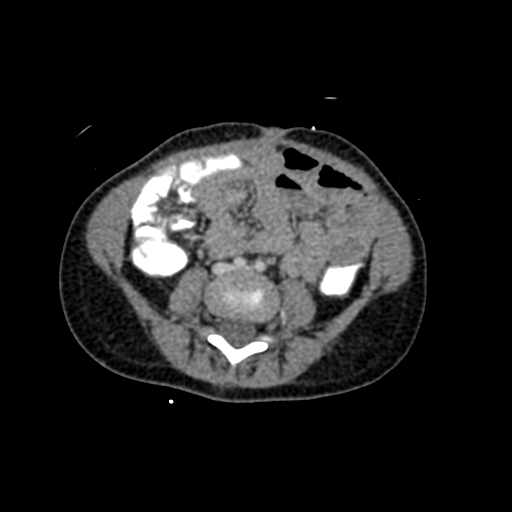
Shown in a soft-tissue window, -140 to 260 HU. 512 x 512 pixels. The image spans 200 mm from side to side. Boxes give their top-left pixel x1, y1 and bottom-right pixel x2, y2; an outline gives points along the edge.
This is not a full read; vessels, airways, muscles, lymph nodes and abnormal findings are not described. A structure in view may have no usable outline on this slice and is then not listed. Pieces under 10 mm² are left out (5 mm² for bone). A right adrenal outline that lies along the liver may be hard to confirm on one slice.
CT, axial slice, boy, younger than 2 years, IV and bladder contrast given.
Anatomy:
Small intestine: outline [265, 143, 288, 144, 322, 158, 351, 174, 377, 198, 377, 231, 365, 261, 329, 262, 323, 267, 317, 282, 311, 284, 293, 277, 280, 277, 278, 263, 281, 257, 276, 253, 212, 259, 203, 240, 211, 222, 202, 213, 197, 224, 175, 233, 150, 221, 132, 226, 130, 210, 134, 200, 158, 168, 188, 158]
Large intestine: outline [146, 223, 161, 226, 169, 238, 187, 253, 187, 262, 176, 273, 168, 277, 156, 277, 142, 271, 135, 264, 131, 255, 132, 234, 138, 225]; outline [357, 262, 363, 262, 365, 265, 361, 267, 355, 274, 350, 290, 344, 297, 328, 297, 322, 295, 318, 291, 318, 284, 324, 273, 326, 266, 329, 264, 346, 266]
Skeleton: outline [210, 334, 217, 334, 221, 336, 233, 348, 237, 350, 243, 348, 254, 341, 264, 341, 267, 344, 267, 347, 262, 351, 252, 353, 236, 363, 232, 364, 223, 352, 208, 340, 207, 337]; x1=251 y1=290 x2=262 y2=301
Outer skin contour: outline [230, 122, 317, 129, 337, 135, 356, 146, 383, 173, 408, 206, 424, 246, 425, 308, 408, 351, 377, 380, 353, 390, 317, 398, 265, 402, 216, 400, 118, 374, 93, 359, 73, 335, 61, 301, 59, 270, 67, 232, 81, 204, 106, 179, 166, 139, 188, 129]